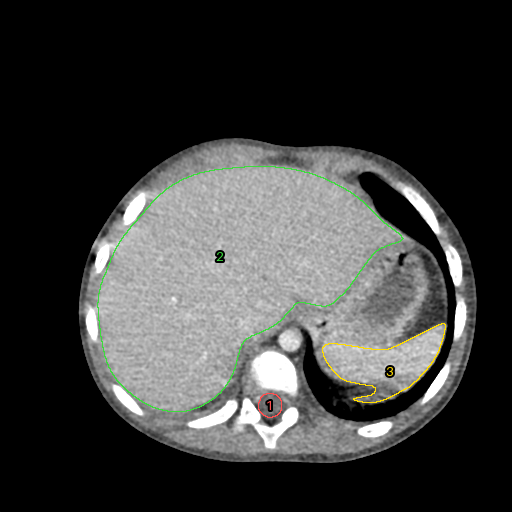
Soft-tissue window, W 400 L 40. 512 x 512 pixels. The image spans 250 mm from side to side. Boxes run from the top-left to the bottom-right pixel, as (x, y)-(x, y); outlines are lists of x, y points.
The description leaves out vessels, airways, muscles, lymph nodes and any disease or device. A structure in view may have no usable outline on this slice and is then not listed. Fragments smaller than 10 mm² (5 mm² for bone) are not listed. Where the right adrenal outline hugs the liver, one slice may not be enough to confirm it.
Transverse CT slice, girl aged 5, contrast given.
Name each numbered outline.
1: spinal canal
2: liver
3: spleen
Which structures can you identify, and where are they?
Spinal canal: outline (266, 393) (276, 394) (281, 400) (280, 412) (272, 417) (267, 417) (263, 415) (258, 409) (258, 402) (260, 397)
Left lung: outline (308, 353) (313, 357) (313, 361) (318, 372) (315, 379) (315, 383) (322, 396) (327, 401) (327, 404) (324, 403) (317, 396) (308, 381) (308, 376) (304, 368); outline (449, 335) (450, 343) (443, 364) (439, 368) (427, 388) (416, 399) (414, 399) (402, 409) (390, 415) (374, 417) (372, 419) (345, 416) (337, 411) (349, 413) (351, 415) (357, 412) (364, 414) (367, 412) (372, 412) (379, 406) (386, 406) (391, 402) (397, 400) (401, 396) (407, 394) (432, 369) (442, 352) (444, 344); outline (366, 174) (380, 180) (404, 198) (433, 233) (443, 253) (446, 270) (452, 286) (454, 307) (452, 311) (452, 325) (449, 330) (450, 299) (448, 296) (447, 277) (438, 258) (429, 247) (389, 219) (377, 207) (374, 198) (362, 184) (362, 178); about 9.5 cm² on this slice
Esophagus: outline (301, 308) (314, 309) (324, 313) (328, 319) (327, 328) (324, 331) (320, 332) (308, 325) (298, 314) (298, 310); about 1.2 cm² on this slice
Liver: outline (244, 166) (284, 167) (323, 177) (357, 196) (403, 238) (377, 250) (333, 303) (321, 306) (298, 302) (276, 324) (247, 338) (241, 345) (229, 381) (214, 398) (186, 411) (152, 407) (128, 392) (116, 380) (106, 362) (97, 307) (102, 278) (123, 235) (166, 188) (199, 172); about 108.8 cm² on this slice
Spleen: outline (441, 323) (445, 324) (444, 334) (431, 364) (409, 387) (380, 401) (354, 400) (356, 397) (370, 395) (375, 388) (340, 378) (323, 356) (322, 347) (328, 343) (387, 349); about 11.9 cm² on this slice
Stomach: outline (389, 247) (413, 251) (426, 271) (425, 294) (411, 322) (396, 339) (380, 347) (326, 339) (324, 334) (330, 326) (331, 309) (373, 256); about 16.5 cm² on this slice
Skeleton: (86, 308)-(97, 340); (95, 243)-(114, 272); (113, 385)-(142, 414); (124, 192)-(145, 225); outline (232, 400) (235, 402) (236, 407) (231, 415) (224, 421) (203, 428) (191, 427) (188, 424) (189, 422) (216, 412) (221, 409) (228, 401); outline (246, 398) (252, 403) (259, 413) (260, 417) (257, 423) (269, 428) (277, 425) (282, 421) (282, 416) (287, 409) (291, 407) (296, 409) (296, 420) (277, 437) (275, 440) (274, 447) (271, 448) (266, 446) (264, 439) (253, 424) (238, 423) (238, 419) (241, 415) (243, 401); outline (267, 351) (277, 352) (283, 355) (292, 364) (296, 376) (296, 388) (294, 393) (282, 389) (263, 387) (259, 383) (255, 375) (256, 373) (253, 370) (253, 362) (257, 357); (358, 422)-(391, 437); outline (404, 188) (411, 189) (428, 205) (437, 222) (437, 226) (439, 229) (438, 233) (433, 230) (424, 216) (409, 200) (403, 191); outline (446, 365) (448, 365) (448, 372) (444, 382) (429, 399) (422, 402) (431, 384); (446, 246)-(461, 285); (455, 301)-(465, 337)
Outer skin contour: outline (217, 137) (251, 138) (287, 145) (338, 144) (369, 150) (411, 173) (455, 225) (467, 249) (475, 283) (475, 325) (471, 348) (463, 374) (449, 400) (410, 436) (377, 453) (347, 461) (222, 461) (175, 449) (145, 435) (117, 414) (100, 392) (84, 355) (78, 322) (80, 285) (92, 244) (121, 198) (148, 170) (178, 150)